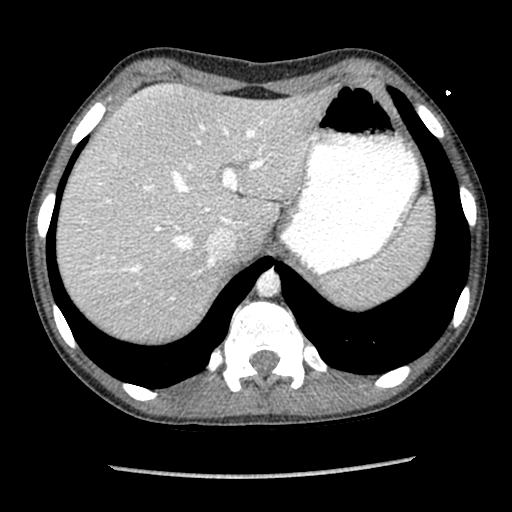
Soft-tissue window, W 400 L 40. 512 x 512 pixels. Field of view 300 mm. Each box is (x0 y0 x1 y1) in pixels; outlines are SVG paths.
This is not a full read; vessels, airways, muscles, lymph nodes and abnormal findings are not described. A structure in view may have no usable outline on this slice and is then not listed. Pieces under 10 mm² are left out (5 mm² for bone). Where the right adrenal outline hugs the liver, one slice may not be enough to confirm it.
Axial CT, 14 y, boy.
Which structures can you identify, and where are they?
Right lung at outline M52 221L55 226V264L72 304L103 334L136 346H166L186 337L200 325L235 276L261 258L269 257L273 262L257 276L235 306L223 338L210 352L203 368L165 387H145L119 379L103 369L76 340L50 284L46 240Z. Liver: outline M161 83L186 84L214 94L258 101L290 98L329 84H334V87L315 119L295 192L287 204L277 203V217L253 255L225 276L188 333L166 343L137 344L103 330L75 304L60 270L57 230L66 187L87 144L131 96Z. The spinal canal is at (248 348 280 374). Stomach at outline M348 79L371 84L389 102L416 150L421 180L405 221L383 248L361 261L323 275H313L278 243L276 230L298 191L318 118L339 83Z. The left lung is at outline M392 89L405 97L439 143L449 163L467 223L469 259L465 282L451 317L429 347L396 367L375 373H356L334 367L322 358L286 301L278 268L284 264L334 308L350 314H365L403 294L428 267L438 230L434 189L426 160L394 102Z. Spleen at outline M424 194L430 203L431 229L427 260L420 272L400 292L371 307L351 311L338 305L324 291L319 279L370 260L383 252L403 230Z. Skeleton: outline M50 194L54 196L53 208L51 211L49 224L45 234L41 235L38 230V215L44 200Z; outline M54 306L57 307L60 311L71 332L74 342V345L72 347L65 341L59 332L54 318Z; outline M97 103H100L105 108L99 121L86 135L78 141L73 142L72 137L75 129L84 116Z; (124 384 155 400); (209 351 221 369); outline M255 302H268L286 311L302 338L301 350L308 346L313 347L325 365V370H317L303 358V380L299 387L294 388L291 386L294 380L292 376L273 372L280 360L278 354L273 350L261 349L252 353L248 359L256 372L240 377V388L233 391L223 374L227 368L225 343L237 309L241 310Z; outline M405 366L408 368L407 375L397 385L392 387H381L376 385V382L383 375Z; outline M420 106L425 107L437 120L443 132L441 136L435 135L424 123L418 112Z; outline M465 288H467L469 294L467 309L462 320L457 325H454L453 320L456 305L460 295Z; (460 188 475 224). The outer skin contour is at outline M155 47L182 48L260 62L299 58L341 48L372 50L400 66L439 107L463 145L483 190L488 215L487 266L479 307L467 335L445 365L416 392L384 410L335 421L296 425H166L144 421L121 411L91 390L66 365L43 327L32 294L25 244L30 201L52 148L81 104L122 59L139 50Z.